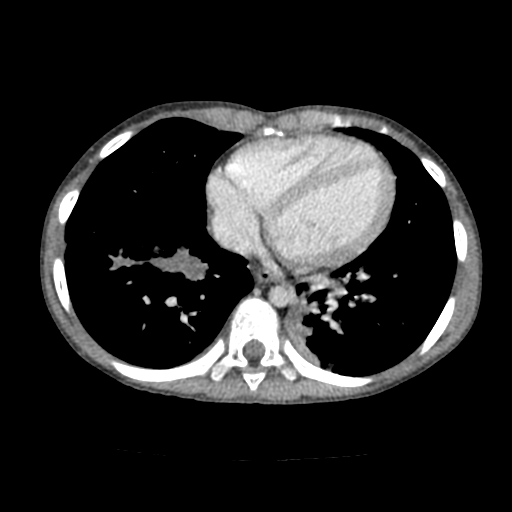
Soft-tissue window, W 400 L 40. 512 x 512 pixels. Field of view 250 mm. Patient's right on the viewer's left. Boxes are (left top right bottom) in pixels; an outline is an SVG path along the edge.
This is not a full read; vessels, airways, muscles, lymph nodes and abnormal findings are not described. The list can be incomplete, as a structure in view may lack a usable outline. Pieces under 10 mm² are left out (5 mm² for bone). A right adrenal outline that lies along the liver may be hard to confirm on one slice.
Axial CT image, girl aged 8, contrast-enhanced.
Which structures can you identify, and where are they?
Right lung: outline M168 118H186L219 132L239 135L215 158L205 177L204 227L207 235L221 249L245 261L253 285L233 306L215 336L200 351L192 350L194 353L190 359L170 367H148L111 353L89 333L78 316L66 276V225L97 166L143 130Z with a hole M148 239L163 247L166 255L178 245L188 246L220 277L210 275L198 283L190 282L181 274L160 272L148 264L122 267L114 272L107 270L111 261L106 254L114 253L119 247L135 259H146L151 253Z with a hole M168 295H176L186 311L201 310L190 319L195 333L179 321L174 308L162 303Z
Heart: outline M321 132L343 134L371 146L387 160L394 172L395 193L389 219L369 246L350 261L331 270L310 276H292L269 261L245 257L217 242L207 228L205 190L208 175L221 155L232 146L253 138Z
Vertebral canal: (241 340 265 356)
Esophagus: outline M256 264L266 265L274 270L277 274V280L266 289L256 282L252 273L251 267Z
Left lung: outline M357 128L388 136L406 148L441 189L451 217L455 271L435 322L411 352L374 373L346 375L335 369L334 361L324 364L309 347L308 339L314 327L306 324L305 318L312 314L318 316L333 332L342 336L345 333L342 320L335 316L340 303L345 300L352 310L359 304L371 305L378 299L370 291L352 295L348 285L352 280L362 284L372 276L363 265L352 263L387 227L396 201L398 176L383 151L354 131Z; (313 292 323 299)
Bone: outline M56 260H59L63 266L65 283L68 294L67 308L62 304L58 296L54 282L53 267Z; (58 191 77 222); (100 132 130 156); outline M220 340L223 343V351L203 374L156 382L138 380L124 375L115 366L116 364H122L140 369H172L198 360Z; outline M249 299H258L267 303L275 313L277 324L275 331L279 344L277 352L283 361L277 365L264 366L261 360L265 353V346L261 341L252 338L241 349L247 363L244 366L222 365L220 367L223 373L216 380L212 377L213 368L229 353L233 320L241 304Z; (244 372 264 390); outline M286 341H288L292 347L306 361L322 370L329 371L333 374H337L340 376L366 379L367 381L361 385L349 387L327 384L316 379L309 378L298 371L285 352L284 345Z; (422 159 445 185); outline M450 299L454 301V307L447 325L434 343L426 351L423 352L422 349L428 335Z; (454 221 467 259)
Body surface (skin): outline M192 101H224L264 110L304 105L354 108L395 122L428 146L459 185L480 240L481 295L473 323L462 340L425 370L386 390L356 399L296 405L219 403L153 393L126 385L84 359L59 330L42 291L40 246L52 198L80 158L113 128L146 110Z